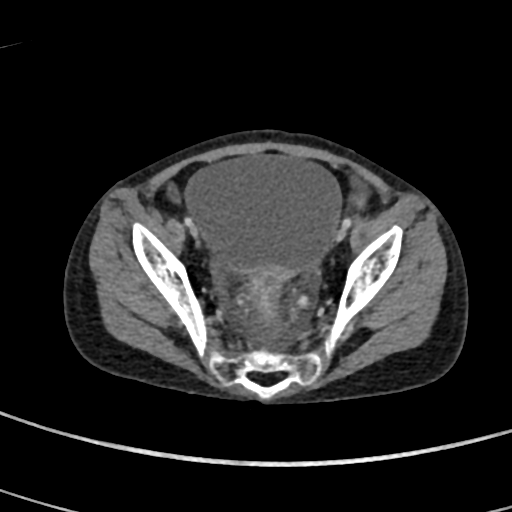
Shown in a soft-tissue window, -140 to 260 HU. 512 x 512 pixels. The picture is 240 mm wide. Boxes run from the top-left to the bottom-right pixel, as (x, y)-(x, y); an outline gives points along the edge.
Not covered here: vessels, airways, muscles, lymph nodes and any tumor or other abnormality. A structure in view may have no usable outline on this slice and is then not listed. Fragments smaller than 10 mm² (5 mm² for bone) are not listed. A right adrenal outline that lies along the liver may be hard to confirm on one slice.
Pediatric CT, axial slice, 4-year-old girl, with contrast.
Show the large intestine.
At (165, 181)-(180, 204); (349, 189)-(370, 211); 1.4 cm².
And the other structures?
- Urinary bladder: outline (267, 154) (315, 162) (327, 169) (339, 186) (341, 212) (333, 235) (324, 253) (307, 266) (235, 265) (220, 256) (206, 241) (187, 206) (185, 188) (198, 170) (223, 160); 31.8 cm²
- Rectum: outline (255, 275) (277, 278) (281, 282) (283, 327) (279, 336) (271, 341) (258, 339) (248, 333) (242, 325) (237, 308) (235, 298) (237, 287) (249, 277); 5.8 cm²
- Bones: outline (136, 223) (155, 236) (185, 269) (205, 327) (205, 345) (201, 355) (185, 324) (138, 260) (133, 245) (133, 226); outline (253, 352) (262, 352) (273, 356) (312, 352) (320, 359) (321, 368) (312, 385) (301, 386) (294, 380) (267, 397) (261, 396) (234, 380) (223, 386) (210, 370) (210, 361) (215, 353) (230, 358) with a hole (250, 369) (286, 369) (290, 372) (290, 375) (271, 387) (263, 388) (244, 376) (245, 372); outline (395, 225) (401, 229) (402, 233) (398, 258) (392, 272) (372, 298) (348, 320) (333, 346) (327, 352) (326, 342) (330, 339) (350, 266) (372, 242)
- Skin surface: outline (250, 129) (301, 132) (337, 142) (399, 176) (426, 195) (439, 209) (459, 245) (468, 288) (468, 319) (463, 345) (452, 366) (442, 376) (426, 385) (398, 393) (333, 404) (289, 407) (213, 399) (153, 387) (106, 373) (78, 352) (64, 318) (64, 272) (76, 234) (94, 204) (121, 179) (173, 152) (215, 136)